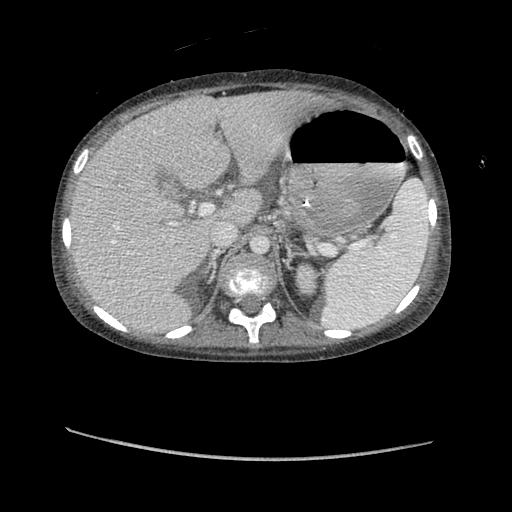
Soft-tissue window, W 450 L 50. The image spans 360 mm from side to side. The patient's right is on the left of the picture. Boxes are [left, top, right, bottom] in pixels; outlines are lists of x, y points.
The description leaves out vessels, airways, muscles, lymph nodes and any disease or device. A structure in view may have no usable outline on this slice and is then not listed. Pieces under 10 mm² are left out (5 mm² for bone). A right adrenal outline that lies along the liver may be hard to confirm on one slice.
Pediatric CT, axial slice, boy aged 12.
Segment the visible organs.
Spinal canal: [239, 295, 261, 313]. Liver: outline 274,90 312,92 333,98 342,105 321,109 299,121 287,133 261,177 250,185 240,178 233,157 220,178 202,190 186,189 167,177 160,180 162,191 193,218 211,216 233,191 241,187 256,189 263,199 257,213 240,230 235,242 226,248 211,245 202,261 173,290 189,306 191,317 188,321 160,331 139,331 126,325 93,298 78,274 71,205 85,165 119,128 172,102 193,95 219,98. Gallbladder at [162, 180, 179, 197]. The spleen is at outline 413,177 423,183 428,207 427,246 413,283 390,311 371,323 349,329 323,326 320,315 326,300 324,275 327,269 349,245 371,235 385,223 392,213 397,193. Stomach: outline 340,108 356,109 388,124 406,147 408,167 390,202 370,226 345,239 327,240 299,229 281,207 284,147 291,132 303,121. The right adrenal gland is at outline 213,246 217,247 222,252 216,258 216,271 214,276 210,283 207,283 207,280 212,272 213,265 212,264 210,266 207,273 203,277 201,276 201,272 209,258. Left adrenal gland: outline 285,243 287,243 290,248 294,251 306,252 308,254 307,256 293,258 287,267 285,264. The left kidney is at [295, 264, 317, 296]. The skeleton is at [62, 219, 71, 246]; [74, 150, 87, 172]; outline 95,306 102,308 114,317 125,327 125,330 123,331 117,329 104,321 95,312; outline 183,325 187,325 191,329 186,334 178,338 170,338 166,336 173,329 181,327; [229, 280, 240, 292]; outline 268,303 273,309 275,317 273,320 267,321 259,327 257,333 257,341 251,342 246,328 241,324 234,323 230,320 230,312 233,309 237,309 245,316 253,318 259,315 262,312 264,306; [236, 278, 257, 291]; [325, 329, 350, 338]; outline 414,286 418,286 418,290 414,298 403,309 397,312 396,308 399,303; [408, 136, 421, 157]; [428, 200, 436, 225]. Outer skin contour at outline 270,68 327,74 357,82 392,104 423,136 443,180 451,228 449,274 434,309 417,327 395,339 348,355 289,363 198,361 149,355 118,345 85,327 70,312 58,291 51,251 56,195 64,168 78,143 118,105 160,84 216,72.